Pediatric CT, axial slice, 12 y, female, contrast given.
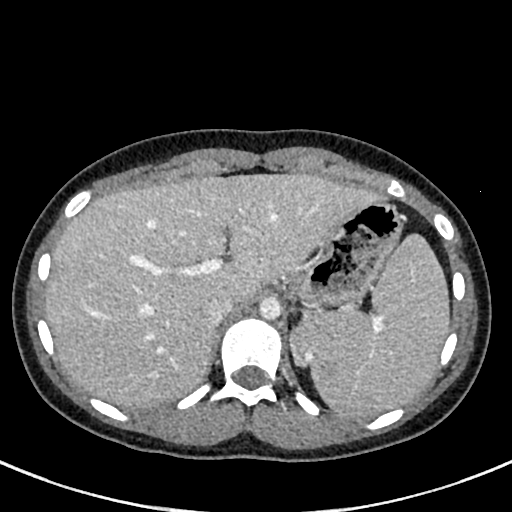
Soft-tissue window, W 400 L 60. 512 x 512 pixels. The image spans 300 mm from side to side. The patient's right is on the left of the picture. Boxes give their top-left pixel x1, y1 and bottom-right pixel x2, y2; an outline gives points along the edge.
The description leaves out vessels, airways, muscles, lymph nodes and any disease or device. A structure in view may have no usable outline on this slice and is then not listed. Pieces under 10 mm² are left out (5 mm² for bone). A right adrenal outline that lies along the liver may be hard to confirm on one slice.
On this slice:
Spinal canal: outline [243, 367, 258, 368, 263, 373, 265, 379, 264, 382, 255, 389, 247, 389, 240, 385, 237, 382, 237, 373]. The liver is at outline [276, 174, 323, 176, 380, 193, 386, 198, 362, 205, 347, 214, 296, 267, 238, 304, 226, 316, 213, 339, 202, 379, 180, 400, 150, 409, 127, 409, 96, 397, 77, 385, 58, 358, 45, 313, 54, 248, 69, 221, 92, 200, 115, 190, 191, 179]. Spleen at outline [411, 233, 421, 235, 429, 244, 447, 288, 449, 323, 435, 373, 428, 387, 401, 407, 365, 419, 342, 415, 320, 395, 312, 379, 311, 368, 297, 348, 294, 339, 296, 327, 324, 313, 345, 309, 368, 312, 374, 286, 388, 259]. Stomach at outline [378, 202, 392, 205, 404, 224, 397, 244, 364, 298, 334, 308, 305, 307, 287, 291, 288, 280, 318, 258, 323, 243, 341, 221, 358, 209]. Left adrenal gland: x1=289 y1=333 x2=307 y2=368. Skeleton: x1=38 y1=254 x2=50 y2=280; outline [41, 320, 46, 323, 50, 332, 53, 346, 52, 353, 49, 353, 46, 350, 40, 339, 38, 332, 38, 323]; outline [82, 192, 89, 193, 89, 199, 87, 203, 75, 214, 68, 217, 65, 213, 67, 205, 75, 196]; outline [92, 399, 97, 399, 113, 406, 123, 414, 126, 417, 126, 419, 117, 420, 100, 412, 92, 405]; outline [204, 385, 207, 385, 209, 389, 194, 404, 182, 409, 178, 407, 178, 404, 183, 399]; outline [245, 319, 260, 320, 278, 333, 281, 344, 279, 361, 273, 379, 264, 369, 255, 364, 243, 365, 229, 376, 234, 383, 250, 391, 270, 385, 276, 398, 275, 401, 263, 397, 256, 403, 248, 405, 232, 395, 211, 399, 226, 384, 222, 360, 222, 343, 226, 332, 234, 324]; x1=296 y1=393 x2=318 y2=415; outline [397, 409, 400, 409, 402, 411, 402, 414, 397, 420, 380, 428, 371, 429, 368, 427, 381, 415]; x1=388 y1=180 x2=403 y2=196; outline [437, 214, 442, 215, 450, 223, 453, 229, 453, 235, 450, 239, 446, 239, 435, 226, 434, 218]; outline [452, 334, 455, 334, 456, 336, 455, 347, 450, 358, 446, 363, 443, 364, 441, 362, 441, 352, 446, 340]; x1=453 y1=272 x2=464 y2=299. Outer skin contour: outline [207, 128, 310, 129, 362, 140, 412, 166, 456, 206, 471, 229, 483, 259, 491, 299, 491, 326, 485, 356, 471, 387, 442, 421, 421, 435, 393, 447, 333, 461, 292, 463, 257, 459, 186, 459, 137, 451, 102, 439, 64, 418, 41, 397, 22, 363, 12, 321, 16, 265, 37, 218, 72, 177, 103, 156, 146, 138].